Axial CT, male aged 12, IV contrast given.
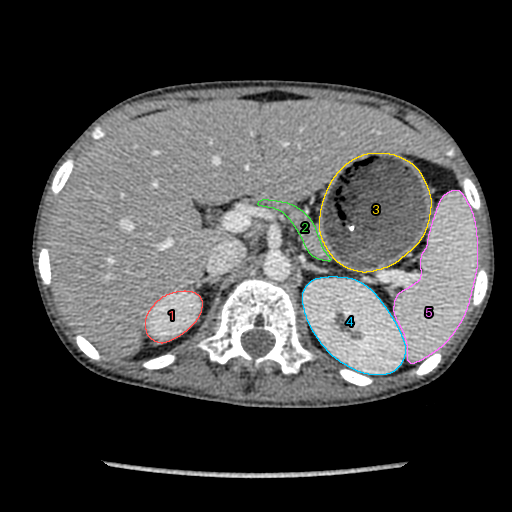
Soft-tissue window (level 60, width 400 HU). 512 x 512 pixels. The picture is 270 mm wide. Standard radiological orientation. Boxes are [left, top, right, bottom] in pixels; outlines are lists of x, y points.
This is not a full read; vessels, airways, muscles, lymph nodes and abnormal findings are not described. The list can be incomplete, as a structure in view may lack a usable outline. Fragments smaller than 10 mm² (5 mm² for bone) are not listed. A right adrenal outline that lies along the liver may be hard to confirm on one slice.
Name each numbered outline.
1: right kidney
2: pancreas
3: stomach
4: left kidney
5: spleen
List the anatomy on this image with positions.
Liver: outline 218,99 256,102 324,99 372,107 426,138 441,153 446,165 404,152 369,150 347,159 325,183 303,197 289,200 238,197 222,204 193,201 205,227 228,232 232,237 220,242 210,252 198,279 151,302 143,318 143,334 135,353 126,357 108,355 69,322 56,298 47,235 52,208 81,157 109,134 143,116; 127.9 cm²
Right kidney: [145, 290, 202, 343]; 6.1 cm²
Right adrenal gland: [196, 275, 219, 287]
Spinal canal: [242, 330, 271, 357]
Pancreas: outline 262,199 287,202 302,210 310,218 315,226 321,245 331,259 328,261 312,256 306,249 300,235 290,220 277,209 258,205 258,201; 3.6 cm²
Left adrenal gland: [299, 253, 328, 273]
Left kidney: outline 328,276 347,277 363,283 386,307 405,344 404,358 394,371 386,374 357,371 332,356 320,343 306,319 302,292 311,280; 20.0 cm²
Stomach: outline 367,153 394,154 412,163 427,185 431,207 425,232 410,251 387,267 362,272 347,268 332,257 320,235 319,216 324,195 336,173 352,159; 29.1 cm²
Spleen: outline 451,190 459,190 463,194 475,221 477,268 473,287 465,314 449,339 428,356 410,363 404,334 394,315 394,300 399,292 420,278 420,258 436,208 442,196; 24.1 cm²
Bones: [38, 249, 50, 283]; outline 69,160 72,164 71,171 61,189 55,193 52,189 52,184 55,175 60,167; [76, 336, 99, 359]; [93, 128, 103, 138]; [144, 354, 174, 369]; outline 248,280 270,283 288,295 294,312 297,339 311,355 310,359 299,364 295,372 283,372 281,365 272,359 256,362 275,345 275,336 264,330 246,330 240,336 241,346 250,359 238,355 220,363 212,360 209,352 199,345 216,334 225,303 237,287; [340, 369, 371, 385]; [416, 353, 440, 375]; [464, 179, 479, 208]; [473, 270, 487, 304]
Skin surface: outline 221,80 325,82 383,92 425,111 456,142 481,186 487,205 493,239 493,281 487,304 469,339 437,378 406,393 358,405 247,407 115,381 85,367 65,347 44,308 32,259 35,219 51,171 91,123 123,100 165,86